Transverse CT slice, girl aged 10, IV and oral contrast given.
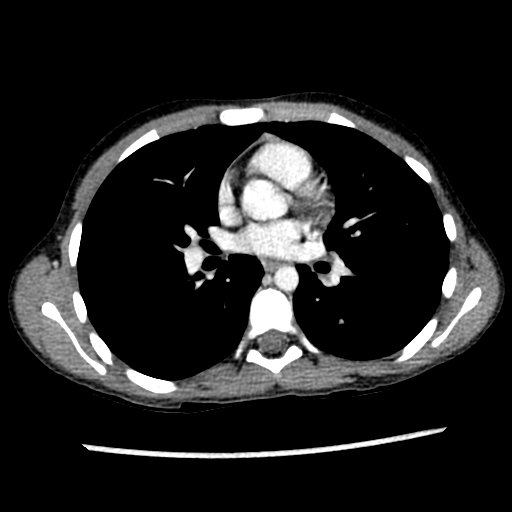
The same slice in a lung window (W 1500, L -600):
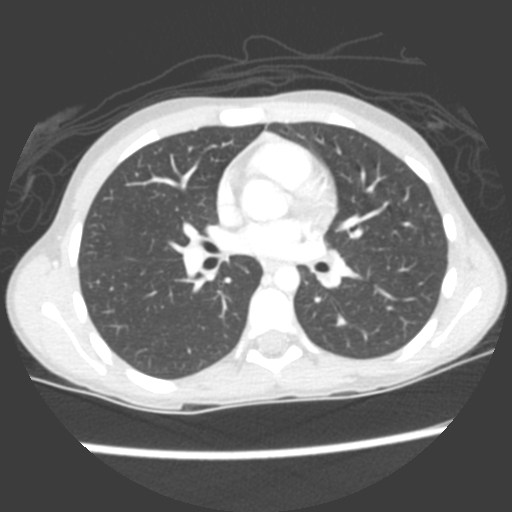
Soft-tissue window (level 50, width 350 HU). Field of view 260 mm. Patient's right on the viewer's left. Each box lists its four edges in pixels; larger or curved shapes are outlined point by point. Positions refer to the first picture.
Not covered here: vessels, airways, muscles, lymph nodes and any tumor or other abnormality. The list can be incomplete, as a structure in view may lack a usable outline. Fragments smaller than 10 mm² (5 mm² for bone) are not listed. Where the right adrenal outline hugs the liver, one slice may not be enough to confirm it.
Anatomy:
Right lung: outline (249, 124) (255, 124) (257, 136) (231, 160) (221, 176) (217, 188) (217, 223) (208, 225) (205, 235) (184, 223) (183, 232) (189, 239) (188, 243) (185, 246) (171, 244) (182, 254) (186, 281) (193, 283) (195, 291) (216, 275) (216, 267) (203, 267) (210, 256) (226, 262) (233, 254) (245, 254) (260, 264) (263, 273) (249, 300) (241, 336) (224, 357) (191, 375) (163, 379) (143, 373) (120, 358) (101, 337) (88, 315) (80, 290) (78, 254) (90, 205) (112, 171) (147, 144) (202, 126) with a hole (194, 166) (195, 169) (183, 188) (181, 177) with a hole (153, 177) (167, 177) (175, 185) (152, 182); left=202, top=240, right=218, bottom=253; 80.6 cm²
Heart: outline (268, 138) (291, 142) (307, 151) (321, 166) (333, 189) (335, 206) (325, 229) (324, 250) (305, 261) (231, 250) (217, 238) (220, 230) (218, 194) (225, 171) (248, 147); 29.7 cm²
Left lung: outline (271, 122) (323, 122) (352, 128) (400, 158) (429, 188) (447, 238) (447, 269) (431, 316) (399, 349) (371, 359) (343, 357) (315, 345) (299, 324) (294, 312) (294, 294) (300, 283) (298, 265) (305, 265) (326, 288) (337, 286) (344, 276) (357, 275) (324, 240) (337, 211) (334, 183) (329, 172) (301, 145) (270, 131) (257, 133) (258, 124) with a hole (371, 211) (377, 213) (347, 230) (340, 228) (349, 217) (361, 217); left=314, top=262, right=328, bottom=271; 64.0 cm²
Spinal canal: outline (271, 330) (280, 332) (285, 339) (285, 344) (284, 347) (278, 351) (265, 352) (262, 350) (260, 346) (260, 337) (264, 333)
Esophagus: left=261, top=258, right=278, bottom=274
Bones: outline (45, 302) (49, 302) (54, 305) (59, 312) (61, 318) (75, 337) (81, 349) (89, 358) (103, 366) (105, 369) (104, 373) (100, 373) (80, 354) (68, 333) (58, 322) (48, 317) (42, 312) (42, 305); left=68, top=225, right=81, bottom=264; left=73, top=293, right=85, bottom=321; left=90, top=334, right=110, bottom=363; outline (152, 130) (154, 130) (157, 134) (157, 138) (145, 143) (122, 159) (120, 158) (127, 148); outline (131, 370) (151, 378) (164, 380) (170, 383) (173, 389) (171, 391) (164, 393) (157, 393) (146, 389) (130, 379) (128, 376) (128, 372); outline (247, 108) (260, 109) (262, 113) (261, 117) (256, 121) (238, 124) (225, 123) (221, 119) (221, 114) (225, 110) (241, 110); outline (292, 346) (297, 347) (301, 351) (301, 354) (284, 365) (276, 373) (258, 363) (249, 361) (247, 359) (247, 356) (251, 350) (255, 350) (266, 359) (278, 359) (283, 357) (288, 349); outline (269, 289) (281, 293) (288, 301) (291, 310) (289, 323) (293, 330) (282, 331) (271, 327) (261, 333) (251, 336) (250, 332) (252, 329) (252, 324) (250, 320) (250, 313) (253, 300) (262, 291); left=328, top=113, right=352, bottom=125; outline (432, 320) (435, 321) (435, 328) (430, 337) (413, 355) (407, 359) (400, 359) (407, 345); left=406, top=158, right=430, bottom=181; outline (475, 288) (479, 288) (481, 292) (477, 303) (461, 315) (445, 338) (439, 344) (434, 346) (432, 344) (433, 341) (446, 330) (458, 315) (466, 298); left=442, top=269, right=456, bottom=296; left=444, top=215, right=455, bottom=239
Skin surface: outline (309, 91) (347, 96) (388, 114) (411, 129) (438, 161) (495, 255) (505, 283) (499, 312) (470, 348) (398, 385) (312, 399) (281, 398) (242, 405) (200, 404) (171, 411) (139, 407) (74, 383) (53, 372) (29, 350) (10, 317) (7, 300) (10, 282) (22, 259) (54, 221) (81, 161) (106, 133) (130, 116) (171, 100) (259, 98)